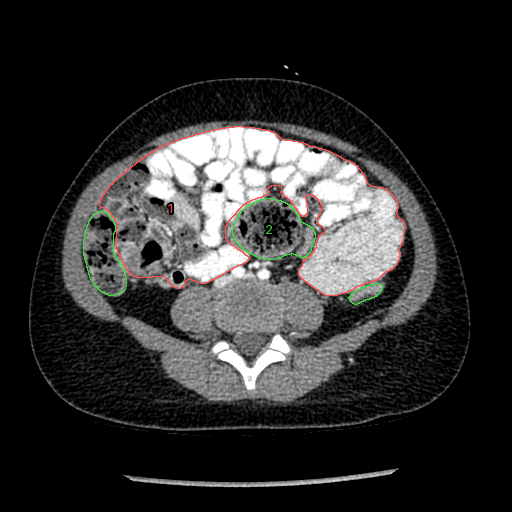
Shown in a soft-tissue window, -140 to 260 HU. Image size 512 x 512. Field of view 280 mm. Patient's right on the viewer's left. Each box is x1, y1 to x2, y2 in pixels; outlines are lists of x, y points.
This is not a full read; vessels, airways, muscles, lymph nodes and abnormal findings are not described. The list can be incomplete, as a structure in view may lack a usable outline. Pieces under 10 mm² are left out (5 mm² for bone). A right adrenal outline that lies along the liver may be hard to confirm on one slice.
Transverse CT slice, 5-year-old boy, IV and oral contrast given.
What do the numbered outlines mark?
1: small intestine
2: large intestine
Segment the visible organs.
| Organ or tissue | Where |
|---|---|
| Large intestine | outline [98, 211, 106, 212, 115, 224, 113, 252, 123, 267, 126, 278, 125, 289, 114, 295, 108, 295, 100, 291, 93, 284, 83, 255, 83, 239, 86, 226, 91, 216]; outline [265, 198, 281, 200, 289, 204, 300, 220, 313, 228, 315, 238, 306, 256, 300, 257, 292, 253, 274, 259, 265, 259, 247, 252, 236, 242, 232, 229, 238, 214, 249, 204]; outline [375, 283, 379, 283, 382, 285, 381, 291, 376, 296, 366, 299, 357, 304, 354, 304, 349, 300, 348, 297, 354, 291] |
| Small intestine | outline [234, 126, 269, 130, 282, 139, 328, 150, 357, 165, 370, 185, 386, 188, 396, 199, 396, 213, 404, 222, 396, 265, 378, 279, 347, 292, 337, 295, 321, 293, 299, 276, 298, 269, 314, 250, 318, 236, 325, 231, 316, 223, 322, 207, 313, 195, 308, 194, 305, 197, 307, 213, 301, 216, 281, 194, 281, 187, 272, 185, 267, 194, 244, 204, 225, 227, 226, 239, 248, 256, 246, 262, 206, 283, 188, 279, 180, 288, 172, 286, 163, 276, 131, 275, 116, 249, 116, 222, 105, 208, 99, 206, 104, 192, 153, 150, 187, 136] |
| Bones | outline [277, 335, 285, 341, 288, 345, 289, 351, 283, 355, 285, 359, 269, 363, 256, 376, 254, 382, 255, 386, 252, 389, 248, 389, 246, 387, 244, 378, 238, 369, 228, 361, 220, 359, 218, 357, 219, 353, 213, 351, 213, 348, 216, 344, 224, 342, 228, 345, 229, 349, 241, 358, 245, 366, 250, 369, 255, 365, 259, 357, 271, 348, 269, 345, 273, 338] |
| Skin surface | outline [244, 77, 299, 80, 347, 100, 394, 141, 437, 204, 453, 239, 465, 281, 469, 342, 463, 363, 451, 384, 425, 407, 344, 429, 220, 429, 174, 433, 125, 427, 83, 413, 66, 403, 42, 375, 29, 334, 32, 277, 48, 223, 81, 167, 121, 121, 155, 97, 193, 82] |